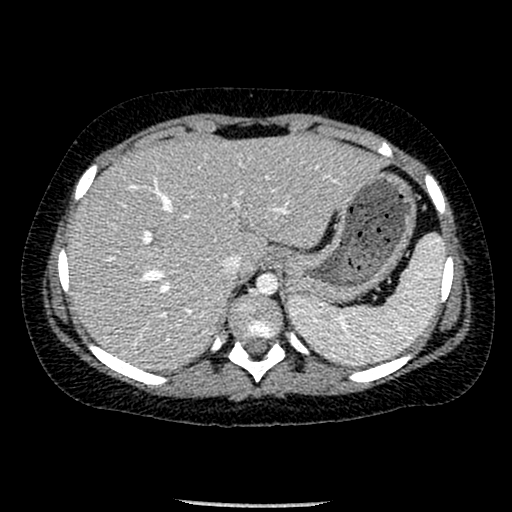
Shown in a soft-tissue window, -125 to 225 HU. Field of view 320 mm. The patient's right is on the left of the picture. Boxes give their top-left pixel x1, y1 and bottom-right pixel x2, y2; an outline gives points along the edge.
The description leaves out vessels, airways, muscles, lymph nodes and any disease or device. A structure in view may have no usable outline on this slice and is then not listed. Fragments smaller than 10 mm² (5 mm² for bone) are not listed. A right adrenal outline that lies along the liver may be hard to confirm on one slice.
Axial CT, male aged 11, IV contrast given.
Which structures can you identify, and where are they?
- Liver: outline [176, 134, 212, 135, 225, 139, 315, 136, 354, 146, 385, 160, 387, 164, 363, 176, 339, 198, 315, 245, 299, 247, 267, 241, 255, 256, 251, 274, 235, 284, 209, 346, 185, 365, 158, 370, 122, 359, 91, 338, 73, 302, 68, 250, 78, 206, 101, 173, 127, 152]; area 176.8 cm²
- Vertebral canal: x1=246 y1=339 x2=267 y2=355
- Stomach: outline [376, 172, 399, 176, 410, 188, 415, 201, 415, 220, 409, 242, 380, 282, 356, 297, 334, 301, 292, 287, 279, 269, 260, 263, 260, 254, 267, 245, 305, 253, 321, 252, 334, 237, 340, 213, 352, 188]; area 40.7 cm²
- Spleen: outline [428, 232, 442, 237, 445, 266, 431, 319, 408, 347, 377, 363, 353, 366, 331, 363, 310, 348, 284, 308, 288, 295, 307, 294, 340, 307, 377, 308, 396, 290, 418, 240]; area 38.8 cm²
- Bone: x1=58 y1=251 x2=68 y2=289; outline [93, 166, 95, 167, 93, 180, 83, 195, 77, 198, 77, 186, 83, 175]; outline [94, 346, 144, 372, 158, 376, 162, 378, 164, 381, 157, 384, 150, 384, 124, 375, 103, 363, 92, 351, 91, 348]; x1=213 y1=338 x2=221 y2=349; outline [236, 343, 238, 343, 241, 346, 247, 354, 247, 358, 252, 362, 260, 362, 265, 360, 268, 356, 268, 353, 275, 345, 278, 345, 283, 350, 283, 357, 268, 368, 257, 381, 247, 369, 233, 362, 230, 359, 230, 353]; x1=291 y1=334 x2=307 y2=352; outline [400, 358, 407, 359, 400, 367, 384, 376, 365, 382, 355, 381, 351, 378, 357, 372, 362, 372]; x1=379 y1=143 x2=391 y2=155; outline [427, 176, 431, 177, 441, 192, 444, 202, 444, 208, 442, 211, 440, 211, 436, 207, 427, 189]; x1=441 y1=258 x2=453 y2=299
- Body surface (skin): outline [205, 86, 336, 90, 373, 96, 410, 113, 439, 141, 461, 174, 477, 209, 489, 251, 495, 294, 489, 355, 480, 375, 463, 394, 439, 405, 406, 407, 350, 421, 219, 427, 99, 409, 73, 399, 51, 380, 30, 341, 20, 294, 20, 269, 26, 237, 50, 179, 77, 135, 107, 109, 143, 94]